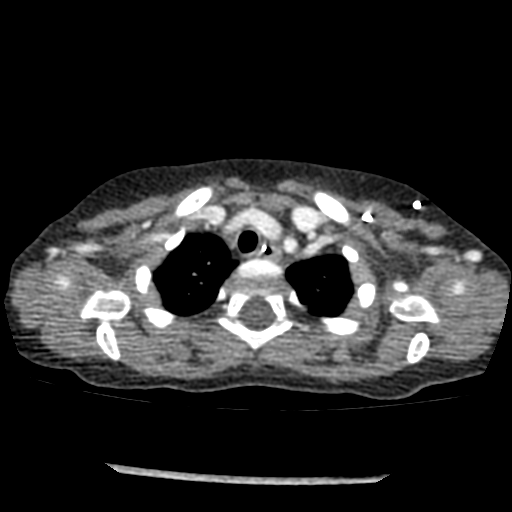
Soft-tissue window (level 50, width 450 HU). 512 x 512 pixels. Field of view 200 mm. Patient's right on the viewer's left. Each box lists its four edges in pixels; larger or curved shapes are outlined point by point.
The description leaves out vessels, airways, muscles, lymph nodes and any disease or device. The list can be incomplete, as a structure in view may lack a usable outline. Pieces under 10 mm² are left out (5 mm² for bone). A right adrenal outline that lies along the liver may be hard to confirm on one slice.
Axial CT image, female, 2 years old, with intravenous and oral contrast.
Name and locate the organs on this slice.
[{"structure": "right lung", "location": ["outline (190, 234) (210, 234) (218, 237) (236, 265) (223, 280) (214, 300) (207, 307) (195, 313) (179, 315) (164, 305) (154, 281) (154, 273)"]},
{"structure": "spinal canal", "location": ["left=241, top=298, right=271, bottom=332"]},
{"structure": "esophagus", "location": ["left=259, top=241, right=282, bottom=262"]},
{"structure": "left lung", "location": ["outline (321, 256) (340, 256) (347, 265) (352, 291) (345, 306) (335, 315) (315, 315) (312, 313) (309, 305) (300, 301) (295, 288) (286, 277) (286, 271) (292, 265)"]},
{"structure": "bones", "location": ["left=81, top=290, right=130, bottom=320", "left=96, top=322, right=119, bottom=359", "left=135, top=266, right=150, bottom=293", "left=145, top=307, right=171, bottom=327", "left=164, top=230, right=184, bottom=249", "left=178, top=188, right=209, bottom=215", "left=219, top=288, right=225, bottom=299", "outline (221, 318) (225, 318) (234, 324) (239, 323) (252, 331) (265, 330) (273, 325) (278, 326) (285, 321) (290, 322) (291, 325) (282, 333) (274, 336) (256, 348) (253, 348) (245, 340) (225, 328) (219, 322)", "left=227, top=292, right=248, bottom=315", "left=240, top=259, right=280, bottom=276", "left=266, top=295, right=285, bottom=319", "left=290, top=293, right=298, bottom=305", "left=316, top=194, right=347, bottom=221", "left=325, top=317, right=356, bottom=335", "left=342, top=246, right=358, bottom=262", "left=358, top=283, right=374, bottom=307", "left=390, top=295, right=438, bottom=323", "left=394, top=282, right=405, bottom=291", "left=407, top=333, right=429, bottom=362"]},
{"structure": "skin surface", "location": ["outline (224, 158) (297, 160) (384, 176) (416, 190) (472, 232) (509, 263) (511, 269) (506, 305) (510, 311) (485, 364) (468, 377) (407, 397) (368, 399) (266, 387) (207, 393) (160, 388) (147, 391) (108, 389) (40, 365) (22, 352) (1, 297) (16, 259) (49, 224) (95, 188) (125, 172)"]}]